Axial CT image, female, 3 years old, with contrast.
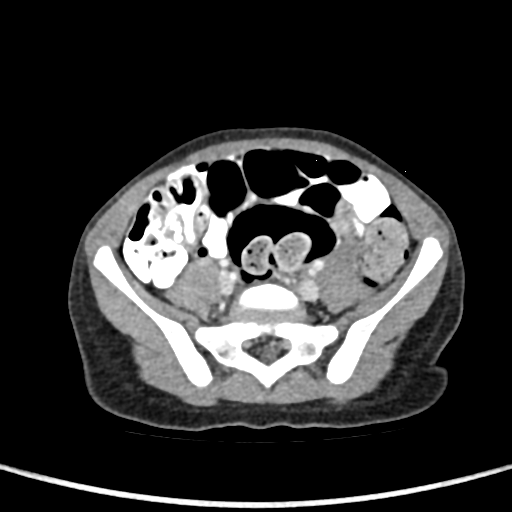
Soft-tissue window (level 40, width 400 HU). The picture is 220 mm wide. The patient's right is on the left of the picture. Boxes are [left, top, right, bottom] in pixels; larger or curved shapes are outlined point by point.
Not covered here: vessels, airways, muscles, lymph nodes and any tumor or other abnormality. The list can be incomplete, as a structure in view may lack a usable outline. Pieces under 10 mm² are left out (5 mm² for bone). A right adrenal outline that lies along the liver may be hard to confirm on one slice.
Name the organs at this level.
Small intestine and large intestine.
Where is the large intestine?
Outline 182,174 191,174 200,183 201,197 193,213 193,231 195,239 208,254 204,260 188,261 170,287 158,289 150,281 144,283 139,280 129,269 122,255 122,243 136,209 148,193; outline 256,147 280,152 297,167 298,181 293,190 275,195 271,200 327,219 333,225 338,241 327,257 316,259 291,273 243,285 236,276 225,241 236,212 231,209 224,216 218,216 211,209 206,173 215,159 237,156; outline 391,203 397,206 406,224 411,241 410,256 402,270 390,282 368,296 362,297 359,291 359,254 362,236 368,223; about 39.4 cm² on this slice.
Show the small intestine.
Outline 204,160 209,161 204,175 204,184 208,192 207,205 209,209 219,218 225,217 230,211 234,212 224,235 226,256 221,259 213,259 210,257 208,248 196,238 194,216 203,195 200,179 191,172 183,172 169,179 165,178 182,166; outline 281,149 349,160 373,174 386,188 391,201 365,224 357,249 356,268 337,251 339,235 329,218 274,201 275,197 293,192 300,180 297,164; about 15.1 cm² on this slice.
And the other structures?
- Skeleton: outline 103,247 111,251 123,276 141,302 161,316 178,323 185,330 208,367 210,379 205,385 197,385 189,379 160,327 139,304 126,295 98,269 94,261 97,252; outline 235,322 271,326 285,322 331,326 335,329 336,335 312,361 292,367 271,384 266,385 253,374 220,362 196,340 196,333 202,328 215,328 with a hole 265,331 272,331 290,343 290,350 269,365 259,362 242,349 242,344 247,339; outline 266,284 276,285 288,290 296,299 295,305 289,309 260,309 246,307 243,304 244,293 251,288; outline 429,238 436,240 439,244 441,254 437,261 413,287 386,310 369,335 351,374 344,381 338,383 330,380 328,377 329,364 342,345 351,326 385,307 394,299 410,274 423,243
- Outer skin contour: outline 230,128 309,128 335,134 392,166 432,198 445,213 461,252 465,289 461,317 443,358 445,385 430,407 398,421 351,429 227,427 209,431 172,431 109,413 92,398 82,373 68,309 70,272 84,229 116,192 149,164 189,140